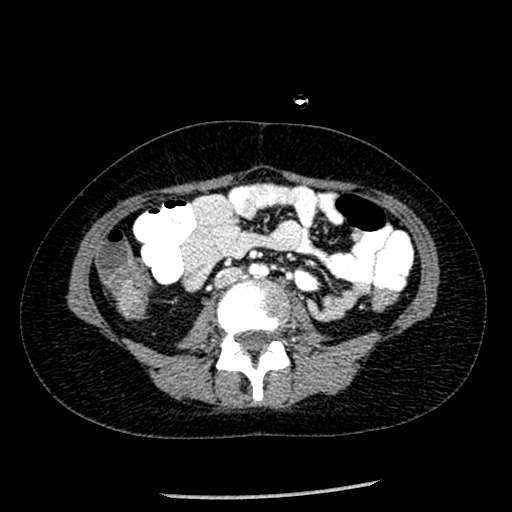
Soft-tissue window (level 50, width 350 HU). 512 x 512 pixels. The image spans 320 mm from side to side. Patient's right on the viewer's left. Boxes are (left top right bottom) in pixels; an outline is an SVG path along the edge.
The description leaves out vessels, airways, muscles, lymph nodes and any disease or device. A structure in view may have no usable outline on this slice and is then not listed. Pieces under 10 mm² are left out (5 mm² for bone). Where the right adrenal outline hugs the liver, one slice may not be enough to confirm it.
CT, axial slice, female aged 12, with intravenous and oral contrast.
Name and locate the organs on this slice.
Large intestine at outline M112 227L118 228L125 235L132 251L142 260L155 285L149 302V315L140 322L130 321L116 310L98 276L95 251Z; (370 288 399 312). Small intestine: outline M254 182L305 186L324 192H354L380 205L393 227L406 231L411 238L413 262L405 277V289L398 292L374 286L359 298L346 316L318 320L309 312L306 298H321L328 292L341 295L350 282L333 276L313 255L258 246L252 247L240 259L226 256L219 260L196 292L187 291L179 281L159 283L140 252L142 245L132 231L134 220L145 209L159 206L166 198L191 200L207 194L224 195L237 184Z; (294 267 323 291). Bones at outline M253 278H263L275 285L281 292L286 309L285 321L272 330L253 328L233 335L240 351L249 358L254 369L258 367L260 357L273 341H278L283 346L288 364L280 369H270L264 374L263 395L260 400L253 397L252 383L243 372L218 369L216 366L222 350L221 344L228 334L218 320L220 302L234 286Z. Skin surface: outline M216 120L298 122L349 134L391 156L422 180L453 212L479 258L487 310L475 363L460 387L440 406L396 427L344 437L251 435L224 439H155L93 423L66 408L47 391L28 361L20 332L22 289L44 236L72 200L119 158L172 130Z.